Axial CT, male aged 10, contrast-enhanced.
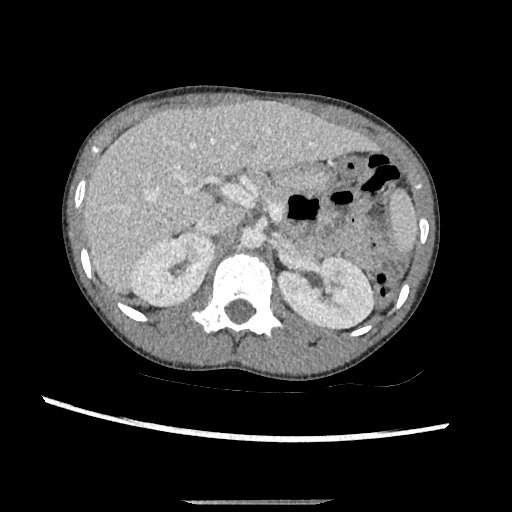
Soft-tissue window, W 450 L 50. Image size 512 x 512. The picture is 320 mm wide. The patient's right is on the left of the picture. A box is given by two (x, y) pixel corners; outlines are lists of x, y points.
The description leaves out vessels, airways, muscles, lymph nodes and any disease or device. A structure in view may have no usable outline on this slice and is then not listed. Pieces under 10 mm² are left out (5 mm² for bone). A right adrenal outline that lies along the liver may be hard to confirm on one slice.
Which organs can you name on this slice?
Spinal canal, liver, spleen, stomach, pancreas, small intestine, large intestine, right kidney and left kidney.
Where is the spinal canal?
At (227, 299)-(252, 323).
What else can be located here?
- Liver: outline (254, 100) (281, 102) (299, 108) (358, 132) (379, 149) (354, 150) (273, 170) (240, 169) (230, 174) (209, 176) (204, 186) (214, 199) (212, 205) (187, 228) (155, 239) (138, 254) (129, 269) (127, 293) (111, 290) (98, 275) (92, 261) (84, 221) (86, 190) (100, 156) (122, 134) (158, 112)
- Spleen: (388, 188)-(416, 252)
- Stomach: (272, 163)-(332, 191)
- Pancreas: outline (256, 172) (266, 174) (275, 185) (282, 188) (285, 191) (284, 200) (280, 204) (267, 201) (264, 198) (258, 185) (249, 177) (251, 173)
- Small intestine: outline (335, 177) (342, 180) (356, 178) (357, 191) (364, 200) (366, 272) (351, 259) (340, 255) (327, 255) (318, 260) (302, 257) (291, 248) (278, 229) (288, 190) (328, 193) (332, 190)
- Large intestine: outline (353, 152) (386, 152) (402, 173) (402, 179) (387, 198) (386, 211) (394, 247) (412, 258) (395, 295) (382, 311) (376, 309) (368, 275) (366, 201) (359, 192) (358, 178) (343, 179) (334, 167) (337, 158)
- Right kidney: outline (187, 230) (205, 234) (215, 246) (214, 256) (199, 286) (191, 295) (174, 305) (156, 306) (146, 302) (130, 287) (130, 271) (133, 264) (156, 240) (162, 237) (177, 238)
- Left kidney: outline (332, 256) (347, 259) (355, 264) (365, 275) (373, 295) (373, 307) (369, 314) (348, 328) (322, 327) (303, 318) (286, 302) (278, 282) (279, 273) (294, 270) (321, 290) (323, 280) (319, 265) (323, 259)
- Skeleton: (75, 180)-(85, 207); (81, 249)-(91, 277); (93, 147)-(97, 152); outline (118, 303) (126, 305) (140, 312) (145, 316) (146, 319) (144, 321) (141, 321) (131, 318) (119, 308); outline (242, 253) (256, 257) (269, 270) (272, 282) (270, 309) (280, 325) (272, 327) (269, 335) (264, 332) (258, 334) (248, 328) (236, 331) (227, 326) (207, 332) (204, 326) (194, 319) (192, 313) (204, 310) (211, 300) (214, 276) (220, 263) with a hole (239, 297) (248, 300) (256, 308) (256, 313) (245, 323) (235, 324) (226, 315) (223, 307) (229, 301); (351, 325)-(371, 336); (396, 285)-(409, 307); (420, 219)-(428, 243)
- Outer skin contour: outline (184, 86) (231, 86) (317, 94) (343, 100) (387, 123) (411, 145) (425, 164) (439, 210) (439, 243) (433, 270) (410, 317) (361, 361) (333, 375) (304, 381) (277, 379) (239, 369) (173, 369) (131, 349) (86, 299) (70, 267) (62, 230) (64, 191) (76, 155) (94, 128) (121, 106) (153, 92)